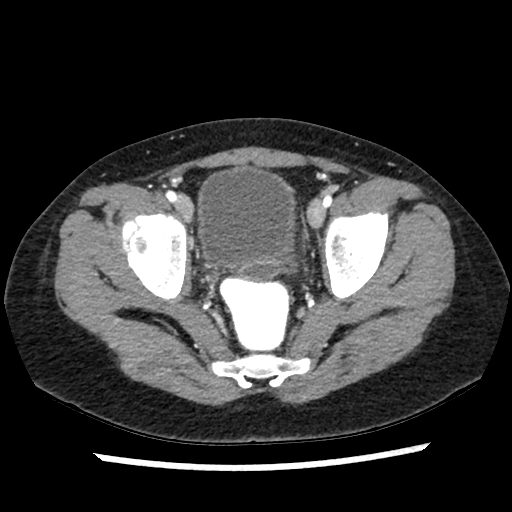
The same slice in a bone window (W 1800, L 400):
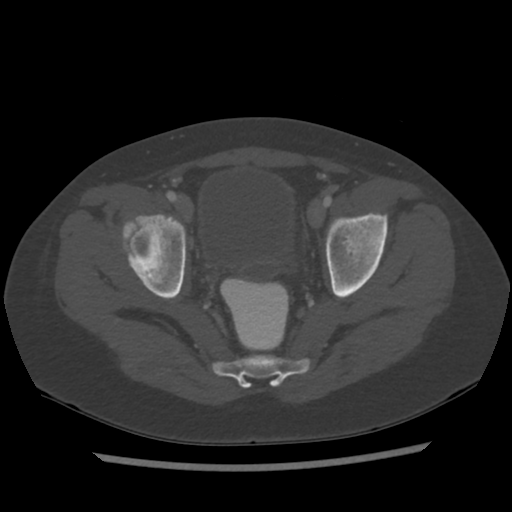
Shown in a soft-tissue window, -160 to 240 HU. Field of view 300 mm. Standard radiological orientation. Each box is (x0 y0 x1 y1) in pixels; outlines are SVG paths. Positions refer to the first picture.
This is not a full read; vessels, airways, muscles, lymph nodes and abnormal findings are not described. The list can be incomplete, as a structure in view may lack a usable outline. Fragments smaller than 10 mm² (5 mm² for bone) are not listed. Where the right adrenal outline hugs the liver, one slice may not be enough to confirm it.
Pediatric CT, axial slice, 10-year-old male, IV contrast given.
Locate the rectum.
Outline M230 275L257 280H281L289 289L287 329L281 346L276 350L256 352L247 351L239 346L230 313L219 293L220 282Z.
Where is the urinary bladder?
Outline M236 167L264 168L292 188L295 195V235L289 254L239 264H217L204 257L197 221L199 187L213 172Z.
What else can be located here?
- Bones: outline M155 214L171 216L185 231L184 277L179 293L173 298L160 297L142 283L129 265L128 252L124 248L122 231L125 223L134 221L140 215Z; outline M263 356L278 359L281 358L293 362L307 358L309 360V368L303 373H296L287 376L277 386L270 385V381L275 379L278 376L277 374L264 377L244 375L243 378L251 384L246 388L242 387L235 378L218 375L212 369V364L215 362H233L243 358Z; outline M370 212L387 215V235L382 255L371 277L352 294L340 298L331 289L325 255L328 230L336 218L355 217Z
- Skin surface: outline M230 118L299 120L363 138L412 161L456 199L483 230L510 279V298L495 343L475 381L438 406L381 429L322 441L248 445H193L138 435L94 419L53 398L36 384L16 343L3 298L12 260L29 227L75 178L111 152L164 132Z